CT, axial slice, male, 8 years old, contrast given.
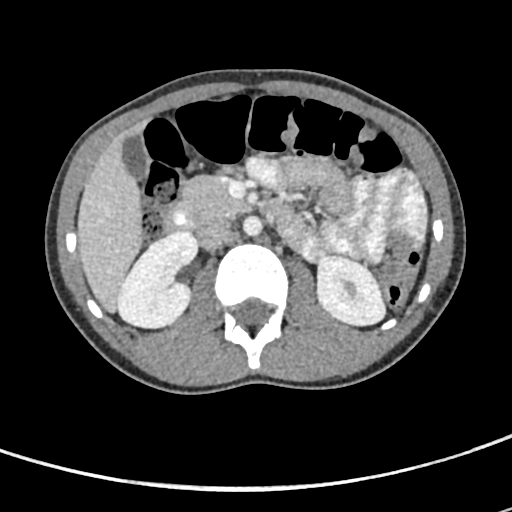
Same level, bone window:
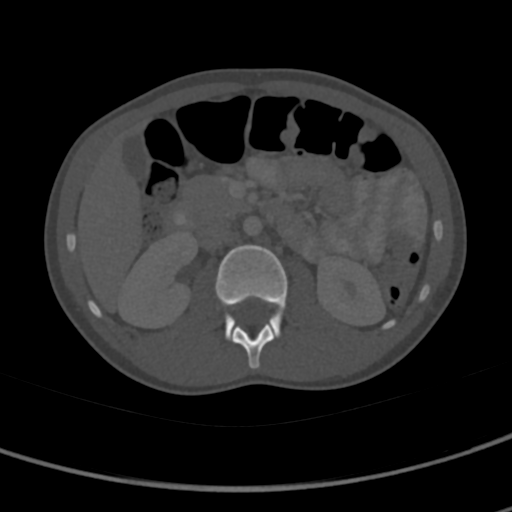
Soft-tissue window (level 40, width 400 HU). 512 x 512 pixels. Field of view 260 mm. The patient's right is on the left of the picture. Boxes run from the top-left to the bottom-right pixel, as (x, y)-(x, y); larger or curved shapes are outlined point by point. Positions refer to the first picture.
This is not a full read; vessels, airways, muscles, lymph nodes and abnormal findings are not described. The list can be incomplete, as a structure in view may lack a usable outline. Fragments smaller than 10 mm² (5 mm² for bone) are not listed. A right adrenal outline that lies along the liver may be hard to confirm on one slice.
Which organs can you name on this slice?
Liver, right kidney, gallbladder, large intestine, duodenum, pancreas, spinal canal, small intestine and left kidney.
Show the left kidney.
Outline (326, 255) (338, 255) (354, 260) (373, 275) (386, 308) (382, 320) (372, 325) (355, 326) (340, 321) (322, 307) (316, 292) (317, 267) (320, 259).
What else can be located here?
Liver: outline (150, 116) (139, 132) (127, 133) (120, 143) (121, 162) (137, 186) (141, 244) (115, 294) (116, 310) (110, 312) (99, 302) (86, 276) (78, 239) (80, 204) (92, 172) (112, 140)
Right kidney: outline (181, 231) (191, 233) (197, 243) (194, 258) (174, 275) (175, 282) (187, 285) (191, 291) (186, 308) (174, 321) (159, 328) (141, 327) (126, 322) (118, 312) (117, 299) (129, 272) (150, 245)
Gallbladder: outline (132, 133) (137, 134) (142, 139) (147, 157) (147, 172) (141, 179) (135, 179) (128, 173) (122, 157) (123, 140) (127, 135)
Large intestine: outline (237, 94) (297, 95) (349, 109) (385, 131) (398, 146) (403, 161) (396, 168) (378, 174) (342, 166) (335, 158) (325, 155) (301, 156) (284, 151) (249, 149) (236, 164) (213, 164) (196, 156) (180, 173) (180, 197) (163, 213) (162, 234) (144, 245) (140, 186) (149, 170) (149, 154) (143, 137) (145, 128) (155, 116) (167, 115) (183, 104); outline (390, 230) (402, 231) (423, 245) (421, 266) (400, 315) (394, 313) (387, 305) (380, 284) (374, 274) (374, 270) (381, 264) (386, 252)
Duodenum: outline (184, 200) (187, 201) (193, 208) (196, 220) (195, 229) (191, 231) (184, 229) (164, 233) (163, 229) (166, 212) (177, 202); outline (276, 201) (285, 203) (291, 210) (290, 219) (284, 223) (279, 223) (270, 213) (264, 215) (260, 210) (262, 206)
Pancreas: outline (199, 176) (212, 176) (218, 179) (225, 190) (239, 203) (239, 212) (233, 219) (224, 222) (210, 223) (202, 223) (199, 220) (194, 205) (182, 195) (182, 189) (185, 183) (192, 178)
Spinal canal: outline (249, 303) (259, 304) (262, 306) (264, 310) (264, 315) (262, 319) (257, 323) (246, 323) (241, 319) (239, 315) (240, 308) (243, 305)
Small intestine: outline (251, 156) (270, 157) (282, 162) (330, 161) (345, 175) (380, 176) (406, 168) (417, 176) (423, 189) (425, 239) (423, 241) (402, 229) (391, 227) (386, 234) (381, 258) (373, 266) (367, 259) (356, 260) (340, 253) (327, 253) (317, 262) (310, 262) (285, 243) (277, 227) (300, 214) (318, 233) (323, 221) (335, 220) (336, 217) (326, 211) (318, 197) (322, 186) (304, 184) (292, 189) (271, 189) (260, 185) (246, 173) (246, 159)
Bones: (66, 233)-(75, 251); (87, 300)-(101, 317); outline (247, 244) (258, 245) (272, 252) (279, 260) (287, 280) (285, 307) (279, 325) (280, 334) (263, 346) (259, 355) (259, 366) (256, 368) (249, 366) (245, 349) (225, 337) (225, 315) (229, 314) (234, 319) (234, 324) (253, 340) (269, 322) (278, 306) (254, 296) (232, 305) (224, 305) (215, 290) (218, 268) (224, 257) (233, 248); (382, 320)-(395, 329); (418, 284)-(429, 301); (433, 220)-(442, 240)
Skin surface: outline (222, 69) (296, 69) (337, 78) (414, 118) (443, 153) (463, 207) (465, 257) (462, 272) (451, 299) (431, 328) (408, 353) (380, 373) (357, 383) (329, 389) (257, 384) (203, 394) (163, 391) (133, 379) (109, 363) (84, 338) (61, 306) (48, 273) (44, 235) (51, 191) (71, 147) (100, 118) (146, 92) (183, 76)